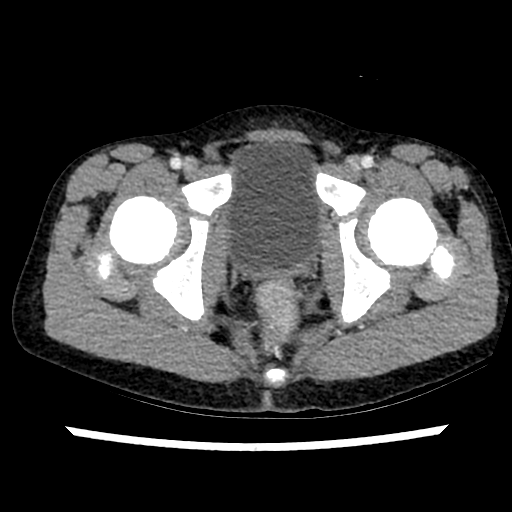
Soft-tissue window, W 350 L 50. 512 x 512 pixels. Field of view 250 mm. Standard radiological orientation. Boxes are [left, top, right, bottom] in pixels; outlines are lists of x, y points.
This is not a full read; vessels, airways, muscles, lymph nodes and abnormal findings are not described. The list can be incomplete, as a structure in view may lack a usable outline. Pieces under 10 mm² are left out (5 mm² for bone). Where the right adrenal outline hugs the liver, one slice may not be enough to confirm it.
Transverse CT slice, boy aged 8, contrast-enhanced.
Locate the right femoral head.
Outline 102,250 109,250 115,258 114,272 113,275 108,279 100,278 97,271 96,257 97,254; outline 142,195 155,196 167,204 174,213 178,225 178,239 175,247 164,259 152,264 134,264 123,260 114,251 108,237 112,218 119,205 130,197.
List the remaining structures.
- Urinary bladder: outline 261,142 300,146 312,153 315,162 314,187 321,216 319,242 307,266 280,281 258,279 242,273 232,263 229,250 226,217 233,193 232,155 244,146
- Rectum: outline 287,281 293,281 300,319 289,338 284,343 277,342 273,346 272,352 268,354 261,347 261,326 256,303 256,291 265,282 281,283
- Left proximal femur: outline 395,197 413,198 423,206 437,232 438,241 453,256 453,271 449,277 438,277 428,261 420,265 394,267 384,264 373,253 366,234 368,220 379,203
- Other bones: outline 192,217 208,223 201,265 201,292 204,309 196,320 182,315 153,285 153,279 157,276 158,271 182,255 188,248 192,234 189,222; outline 224,173 229,174 231,180 231,191 227,200 216,207 209,215 192,209 188,205 187,198 183,193 182,188 195,181; [267, 369, 284, 381]; outline 319,173 330,175 360,187 365,193 355,209 349,211 345,215 338,215 332,206 324,202 319,196 316,189 316,179; outline 353,219 357,220 354,228 354,239 358,250 389,274 389,287 365,313 357,319 347,322 341,312 344,293 344,260 339,237 339,224
- Skin surface: outline 269,104 307,108 358,128 423,140 458,154 481,173 510,228 511,242 510,301 495,343 486,357 442,381 362,407 300,413 231,413 194,409 142,397 58,367 28,352 14,332 13,298 45,202 64,169 82,154 111,142 175,132 231,110